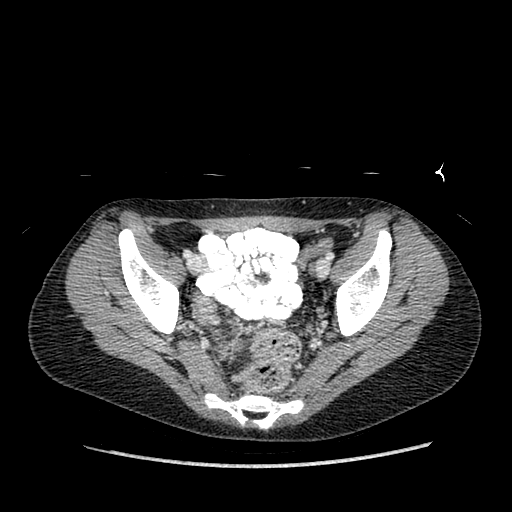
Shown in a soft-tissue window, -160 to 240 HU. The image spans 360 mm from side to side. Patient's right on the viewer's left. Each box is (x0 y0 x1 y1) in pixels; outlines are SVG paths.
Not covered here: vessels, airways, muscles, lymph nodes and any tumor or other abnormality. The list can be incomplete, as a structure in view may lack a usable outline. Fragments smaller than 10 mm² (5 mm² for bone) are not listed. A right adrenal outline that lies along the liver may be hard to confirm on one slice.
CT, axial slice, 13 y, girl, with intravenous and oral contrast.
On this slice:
The large intestine is at outline M196 295L204 296L214 301L216 309L221 317V319L218 322V326L221 332L217 337H214L210 331L203 327L197 321L195 317Z; outline M238 339L244 341L243 349L241 351L230 349L228 351V358L223 361L221 360L218 352L220 344L228 340Z; outline M272 328L287 330L294 333L299 338L300 351L296 361L293 364L274 358L253 360L250 357V345L252 338L258 332Z; outline M322 238H331V248L328 251L312 257L304 269L299 268L298 257L302 249Z; 15.6 cm². Small intestine at outline M253 228L281 232L298 243L294 263L302 301L285 318H243L201 292L196 285V279L208 269L198 247L199 239L207 234L223 237Z; 38.2 cm². Rectum: outline M263 360H278L288 364L292 368L291 378L288 384L282 390L269 394L257 393L249 390L241 383L239 376L242 370L250 363Z; 7.2 cm². Bones: outline M125 229L131 230L138 251L145 262L158 275L173 284L178 291L177 320L170 333L160 331L147 319L127 288L122 271L118 241L120 233Z; outline M208 393L216 395L225 402L237 401L246 395H255L266 397L279 404L300 400L303 405L298 412L283 413L279 415L271 425L263 428L253 421L265 418L269 413L267 411L243 409L241 411L242 415L247 419L241 423L227 410L209 407L205 401V395Z; outline M381 230H385L391 238L386 294L381 305L367 323L352 334L344 335L340 331L337 320L336 292L371 257Z. Skin surface at outline M300 196H349L388 202L424 223L453 251L475 290L481 331L468 369L450 389L396 417L334 439L301 443L239 441L189 433L122 409L58 383L38 365L28 339V320L34 299L63 248L102 206L126 198L187 200Z.